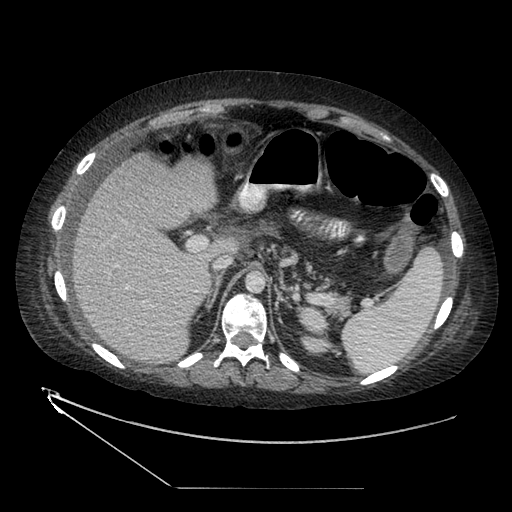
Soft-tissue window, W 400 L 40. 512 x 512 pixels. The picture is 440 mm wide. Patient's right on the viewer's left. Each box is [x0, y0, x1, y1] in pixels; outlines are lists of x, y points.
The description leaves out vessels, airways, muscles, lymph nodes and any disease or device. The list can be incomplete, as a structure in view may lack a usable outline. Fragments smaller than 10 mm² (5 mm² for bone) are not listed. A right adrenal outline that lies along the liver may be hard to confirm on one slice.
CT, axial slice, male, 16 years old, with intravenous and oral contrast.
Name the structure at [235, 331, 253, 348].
Spinal canal.
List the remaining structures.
Liver: outline 144,150 156,154 168,167 189,155 208,161 213,168 217,203 203,213 192,212 175,227 160,229 165,237 190,256 199,254 223,237 233,236 238,241 236,252 216,257 207,264 211,284 189,319 185,351 174,361 159,364 139,363 104,343 84,320 72,281 76,234 88,203 112,170 132,154
Large intestine: [153, 126, 246, 157]; outline 335,127 348,129 388,150 412,158 426,171 429,186 439,200 437,213 418,236 409,262 395,274 386,272 382,257 403,214 398,210 360,205 341,196 332,187 324,170 322,139 327,130
Right adrenal gland: outline 223,270 224,273 216,300 211,311 208,313 213,295 211,295 208,303 206,304 207,297 216,277
Stomach: outline 291,126 306,128 313,132 317,139 321,178 319,189 306,196 288,190 274,190 268,194 261,209 249,214 233,212 229,206 230,202 246,179 262,146 275,132
Left adrenal gland: outline 274,282 284,296 294,306 294,311 293,313 291,313 281,302 279,303 280,316 286,330 282,328 278,323 274,312
Small intestine: outline 295,205 318,214 351,221 360,230 362,234 361,240 357,242 349,241 336,243 322,241 314,237 295,226 287,218 286,212 288,208
Spleen: [297, 306, 326, 333]; outline 427,246 432,247 441,260 442,281 435,309 425,330 398,361 373,372 358,370 342,341 345,325 360,312 383,305 406,275 418,252
Left kidney: [299, 336, 331, 354]
Pancreas: outline 307,264 311,265 317,270 338,276 346,282 352,292 353,299 351,311 345,318 335,318 326,311 328,307 335,304 336,298 331,293 315,286 312,281 304,274 304,267
Bones: [51, 206, 66, 230]; [54, 271, 66, 300]; outline 91,153 95,155 93,161 83,173 79,174 76,171 79,163 84,157; outline 95,343 112,353 123,365 123,367 121,368 115,366 105,360 93,348 92,345; outline 196,352 202,355 196,362 186,368 180,367 178,365 182,360; outline 238,294 244,294 251,299 257,300 262,305 265,312 266,330 263,339 260,341 241,327 230,339 230,342 244,351 251,346 260,344 263,354 267,357 267,361 254,356 242,365 236,357 225,356 215,367 213,363 224,350 227,341 222,328 223,310 226,304; outline 282,353 287,355 297,364 297,371 288,369 282,363 280,359 280,355; outline 390,365 394,365 397,367 393,373 372,383 361,383 361,381 371,373 381,370; outline 432,174 438,176 444,182 448,190 447,195 443,196 436,189 431,180; outline 448,297 450,297 452,300 449,313 445,320 438,327 435,328 434,324 437,313 443,302; [451, 232, 463, 257]
Skin surface: outline 215,70 290,72 355,86 405,110 447,151 467,180 485,217 495,253 499,290 495,321 486,342 456,375 434,387 396,399 306,409 206,407 123,389 56,361 35,343 18,307 14,269 26,210 48,167 89,120 117,100 160,82